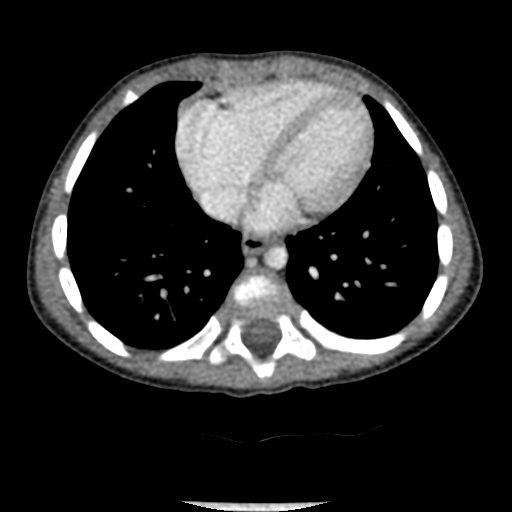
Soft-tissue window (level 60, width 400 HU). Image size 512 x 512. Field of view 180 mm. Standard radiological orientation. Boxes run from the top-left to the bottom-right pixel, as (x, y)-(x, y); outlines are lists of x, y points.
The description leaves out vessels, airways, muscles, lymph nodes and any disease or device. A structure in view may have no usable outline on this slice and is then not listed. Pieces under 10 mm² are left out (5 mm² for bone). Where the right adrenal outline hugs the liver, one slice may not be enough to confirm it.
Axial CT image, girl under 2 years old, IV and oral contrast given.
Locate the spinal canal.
At (243, 321)-(280, 351).
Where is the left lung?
Outline (367, 98) (386, 112) (415, 154) (435, 213) (435, 275) (418, 310) (388, 333) (369, 332) (353, 326) (341, 327) (335, 321) (330, 323) (316, 317) (296, 297) (288, 281) (288, 264) (292, 258) (288, 239) (319, 226) (338, 211) (352, 197) (372, 167) (376, 128) with a hole (310, 263) (320, 270) (318, 282) (306, 273) with a hole (354, 277) (362, 282) (363, 288) (357, 290) (351, 286) (345, 291) (348, 305) (335, 302) (333, 291) (340, 287) (341, 281) with a hole (385, 279) (411, 285) (400, 290) (385, 288) (380, 285).
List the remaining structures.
- Right lung: outline (168, 82) (198, 84) (175, 106) (173, 154) (183, 183) (202, 213) (239, 235) (241, 266) (219, 304) (196, 331) (168, 340) (135, 344) (112, 332) (87, 306) (68, 253) (68, 214) (76, 182) (106, 129) (122, 111) (152, 89) with a hole (155, 271) (160, 271) (164, 279) (150, 284) (140, 280) with a hole (161, 285) (170, 292) (169, 298) (178, 318) (175, 323) (170, 320) (166, 306) (157, 295)
- Heart: outline (286, 79) (318, 80) (351, 93) (370, 118) (372, 148) (356, 187) (332, 211) (314, 223) (292, 231) (259, 234) (215, 217) (200, 205) (180, 167) (176, 135) (186, 111) (199, 101)
- Esophagus: (243, 237)-(263, 252)
- Bones: (52, 216)-(66, 257); (59, 269)-(81, 310); outline (92, 134) (94, 136) (93, 144) (71, 189) (68, 191) (65, 188) (68, 172) (80, 147) (86, 138); (89, 322)-(127, 355); (126, 92)-(136, 102); outline (213, 316) (217, 320) (220, 330) (215, 338) (204, 350) (201, 357) (184, 360) (168, 360) (164, 358) (164, 355) (169, 350) (179, 346) (198, 334) (206, 326); (210, 350)-(219, 361); (224, 327)-(249, 357); (236, 279)-(264, 299); (252, 362)-(274, 377); outline (282, 316) (287, 317) (293, 327) (305, 339) (309, 340) (313, 344) (315, 348) (315, 354) (311, 359) (299, 357) (291, 352) (286, 352) (279, 357) (274, 356) (275, 350) (282, 339) (282, 330) (279, 322); outline (303, 311) (305, 311) (323, 328) (343, 338) (355, 340) (373, 340) (394, 335) (400, 335) (402, 338) (394, 347) (384, 352) (375, 354) (354, 353) (350, 351) (333, 349) (324, 346) (306, 328) (302, 326) (300, 323) (300, 316); outline (386, 103) (389, 103) (401, 115) (413, 131) (420, 144) (420, 151) (414, 149) (405, 138) (387, 109); (424, 276)-(446, 318); (428, 172)-(446, 212); (438, 225)-(452, 264)
- Skin surface: outline (268, 50) (311, 51) (353, 62) (383, 81) (414, 114) (449, 166) (475, 228) (482, 272) (473, 302) (446, 335) (412, 359) (371, 377) (326, 387) (256, 396) (188, 392) (139, 383) (95, 364) (63, 343) (43, 324) (28, 294) (26, 263) (32, 225) (46, 183) (60, 155) (94, 106) (116, 84) (137, 70) (191, 53)